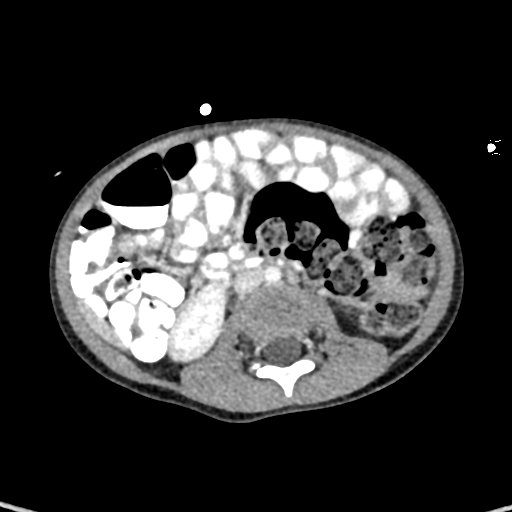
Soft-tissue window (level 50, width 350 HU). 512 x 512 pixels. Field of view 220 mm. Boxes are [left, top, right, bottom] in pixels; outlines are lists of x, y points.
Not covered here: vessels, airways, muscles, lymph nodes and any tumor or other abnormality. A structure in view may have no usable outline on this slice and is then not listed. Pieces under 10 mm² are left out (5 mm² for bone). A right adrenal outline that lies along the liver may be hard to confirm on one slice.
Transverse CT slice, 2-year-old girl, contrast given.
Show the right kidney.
Outline 211,283 223,284 226,288 225,316 221,331 212,346 199,357 185,362 175,361 167,353 167,341 173,323 190,298 201,288.
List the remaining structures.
Large intestine: outline 153,150 161,153 162,165 173,183 167,222 147,229 123,226 115,235 115,243 134,264 150,264 173,275 184,285 186,293 170,324 164,357 158,362 143,362 134,356 120,334 99,313 75,296 70,281 69,255 79,219 106,182 129,162; outline 277,179 292,180 308,190 329,192 335,206 351,226 350,250 358,244 365,223 375,214 386,214 393,221 402,212 418,210 427,217 438,248 432,289 404,281 404,274 396,267 391,268 387,277 370,278 377,298 416,302 423,306 424,316 417,326 399,338 371,335 359,326 360,309 333,300 320,285 307,285 298,262 279,255 269,258 249,254 241,242 249,201 259,187
Liver: outline 76,301 79,301 89,307 113,329 123,342 125,346 124,351 105,342 87,325 78,310 75,303
Small intestine: outline 253,128 306,134 354,148 397,178 411,197 412,205 398,211 393,218 387,211 370,214 361,224 356,244 350,247 353,225 328,189 307,187 291,177 275,177 241,193 233,218 219,243 222,249 226,249 238,242 250,258 264,259 254,267 215,279 195,272 182,277 157,263 133,261 121,251 117,235 122,229 146,232 164,229 170,223 176,183 164,162 163,153 167,148 193,138; outline 393,270 396,270 401,274 401,280 405,285 427,288 427,297 423,300 404,300 379,296 376,291 373,279 389,279 392,276
Bones: outline 304,359 313,362 314,367 310,371 301,374 296,379 293,384 291,395 289,396 285,394 284,389 275,380 269,377 259,377 256,374 256,370 252,367 254,364 259,364 260,367 266,365 287,367 297,361
Skin surface: outline 259,117 300,118 336,126 383,146 408,163 435,191 451,218 462,254 463,289 457,313 444,337 419,364 393,383 339,405 254,421 230,422 141,395 107,379 89,366 72,348 56,318 49,287 49,260 56,231 66,211 83,187 107,167 144,144 205,118